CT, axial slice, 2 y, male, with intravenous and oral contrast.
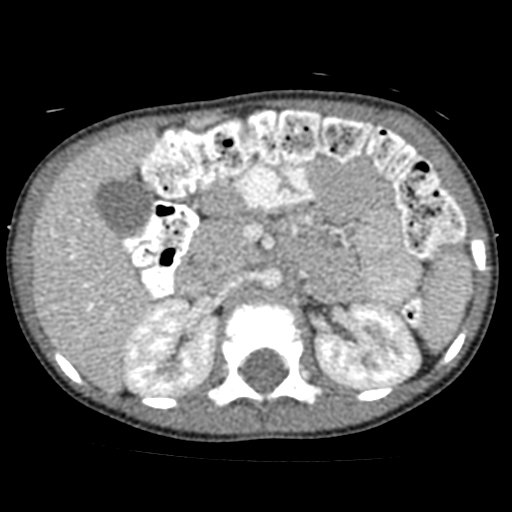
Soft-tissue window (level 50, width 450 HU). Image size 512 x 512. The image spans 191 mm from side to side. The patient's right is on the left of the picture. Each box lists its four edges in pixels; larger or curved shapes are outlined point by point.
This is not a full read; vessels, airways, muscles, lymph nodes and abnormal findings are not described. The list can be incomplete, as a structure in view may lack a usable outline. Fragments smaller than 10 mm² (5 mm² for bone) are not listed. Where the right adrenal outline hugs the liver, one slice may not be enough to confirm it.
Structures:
| Organ or tissue | Where |
|---|---|
| Vertebral canal | outline (259, 348) (267, 348) (276, 351) (281, 356) (285, 364) (285, 375) (281, 383) (274, 389) (265, 392) (252, 389) (248, 386) (242, 376) (242, 365) (245, 358) (249, 353) |
| Liver | outline (152, 126) (157, 128) (156, 133) (140, 156) (133, 174) (101, 179) (91, 191) (91, 203) (99, 224) (119, 240) (131, 269) (151, 302) (125, 333) (119, 360) (123, 388) (117, 393) (110, 393) (90, 382) (46, 335) (34, 303) (31, 236) (50, 184) (75, 156) (106, 138); left=185, top=113, right=229, bottom=129 |
| Gallbladder | outline (109, 179) (131, 180) (143, 185) (149, 191) (151, 195) (151, 211) (141, 233) (134, 236) (114, 235) (100, 221) (94, 206) (94, 189) (100, 182) |
| Spleen | outline (446, 246) (460, 247) (465, 252) (471, 266) (472, 291) (452, 339) (442, 351) (433, 355) (418, 328) (423, 307) (421, 288) (429, 265) |
| Pancreas | outline (211, 219) (228, 219) (239, 224) (243, 232) (244, 246) (237, 254) (231, 257) (218, 257) (202, 251) (195, 245) (192, 240) (195, 231) (201, 224) |
| Duodenum | outline (279, 235) (298, 238) (309, 243) (314, 250) (313, 264) (305, 270) (291, 270) (273, 263) (251, 263) (220, 277) (195, 295) (186, 296) (179, 291) (175, 282) (176, 273) (191, 244) (207, 256) (217, 259) (233, 259) (248, 244) (254, 244) (266, 252) (272, 250) |
| Small bowel | outline (364, 154) (375, 173) (391, 184) (392, 206) (399, 215) (402, 247) (423, 267) (419, 287) (396, 308) (387, 301) (368, 296) (355, 297) (347, 303) (322, 303) (311, 299) (303, 287) (303, 279) (317, 259) (316, 247) (311, 241) (299, 235) (272, 231) (257, 220) (207, 216) (188, 201) (195, 194) (234, 180) (256, 162) (275, 166) (313, 162) (323, 156) (343, 166) |
| Large bowel | outline (258, 108) (314, 110) (378, 124) (395, 131) (416, 147) (438, 171) (441, 185) (452, 195) (465, 217) (464, 242) (461, 245) (444, 243) (427, 261) (410, 253) (403, 244) (401, 213) (394, 205) (394, 187) (378, 174) (366, 153) (344, 163) (320, 154) (312, 160) (303, 161) (267, 163) (256, 160) (230, 179) (197, 191) (186, 199) (199, 223) (191, 232) (187, 248) (173, 272) (174, 292) (151, 299) (122, 244) (123, 238) (140, 236) (152, 216) (156, 195) (140, 176) (142, 156) (166, 126) (179, 125) (201, 131) (237, 116) (244, 118); left=399, top=293, right=421, bottom=329 |
| Right kidney | outline (171, 297) (183, 298) (191, 310) (217, 318) (213, 364) (207, 378) (185, 393) (168, 397) (139, 395) (130, 391) (122, 379) (124, 341) (132, 326) (148, 309) |
| Left kidney | outline (361, 298) (377, 300) (391, 307) (407, 326) (419, 350) (419, 368) (398, 384) (352, 389) (331, 380) (317, 363) (314, 352) (317, 330) (309, 320) (309, 313) (318, 311) (329, 318) (335, 304) (347, 311) (353, 301) |
| Bone | left=55, top=353, right=81, bottom=383; left=142, top=397, right=176, bottom=408; outline (243, 304) (277, 305) (293, 315) (293, 324) (299, 330) (298, 338) (302, 344) (298, 359) (299, 373) (307, 384) (320, 390) (311, 403) (288, 395) (268, 397) (290, 372) (283, 357) (269, 347) (251, 351) (236, 369) (243, 381) (262, 397) (260, 400) (241, 396) (219, 405) (208, 395) (211, 390) (222, 385) (228, 375) (222, 344) (230, 339) (226, 334) (228, 320) (236, 308); left=358, top=388, right=391, bottom=400; left=444, top=333, right=464, bottom=362; left=471, top=240, right=485, bottom=270 |
| Body surface (skin) | outline (304, 88) (370, 94) (413, 109) (443, 134) (471, 172) (493, 224) (498, 284) (485, 335) (466, 367) (440, 392) (390, 421) (364, 431) (319, 439) (221, 443) (178, 440) (112, 419) (69, 395) (49, 375) (28, 344) (1, 267) (1, 248) (14, 207) (35, 167) (70, 135) (121, 112) (255, 91) |